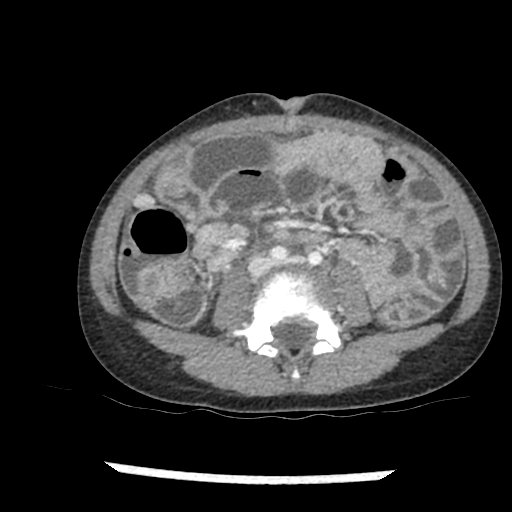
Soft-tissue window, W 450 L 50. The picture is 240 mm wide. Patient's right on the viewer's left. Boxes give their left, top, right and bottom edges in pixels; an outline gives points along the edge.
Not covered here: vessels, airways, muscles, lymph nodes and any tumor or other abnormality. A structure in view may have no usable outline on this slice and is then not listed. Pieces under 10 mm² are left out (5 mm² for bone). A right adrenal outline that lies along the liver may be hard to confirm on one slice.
Pediatric CT, axial slice, 6 y, boy, with intravenous contrast.
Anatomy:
Large intestine: outline (153, 206) (170, 208) (183, 220) (189, 235) (189, 252) (198, 267) (207, 303) (200, 319) (186, 329) (168, 325) (141, 310) (128, 296) (120, 279) (118, 258) (126, 218) (135, 210); left=162, top=146, right=189, bottom=169; left=375, top=296, right=431, bottom=328
Small intestine: outline (319, 127) (363, 134) (395, 147) (446, 193) (462, 231) (465, 271) (457, 291) (439, 311) (434, 313) (398, 293) (373, 309) (361, 270) (337, 253) (334, 237) (327, 238) (304, 254) (294, 254) (281, 244) (273, 245) (259, 255) (230, 267) (206, 293) (198, 261) (191, 252) (190, 230) (180, 213) (166, 204) (128, 210) (130, 198) (153, 170) (184, 170) (189, 165) (192, 145) (203, 138) (233, 131) (306, 131)
Bones: outline (284, 276) (301, 278) (309, 284) (309, 291) (314, 300) (329, 313) (331, 320) (338, 328) (339, 344) (333, 350) (324, 353) (314, 352) (318, 341) (317, 325) (300, 314) (286, 316) (270, 328) (272, 335) (270, 345) (276, 351) (272, 356) (252, 350) (246, 337) (237, 333) (252, 322) (255, 304) (264, 289)
Skin surface: outline (252, 93) (275, 96) (334, 94) (360, 102) (424, 138) (471, 185) (489, 216) (497, 238) (501, 258) (501, 298) (495, 327) (487, 345) (476, 361) (456, 379) (426, 395) (386, 405) (326, 412) (240, 413) (177, 405) (148, 397) (119, 381) (97, 359) (82, 329) (77, 289) (84, 235) (100, 200) (130, 161) (162, 134) (212, 104)